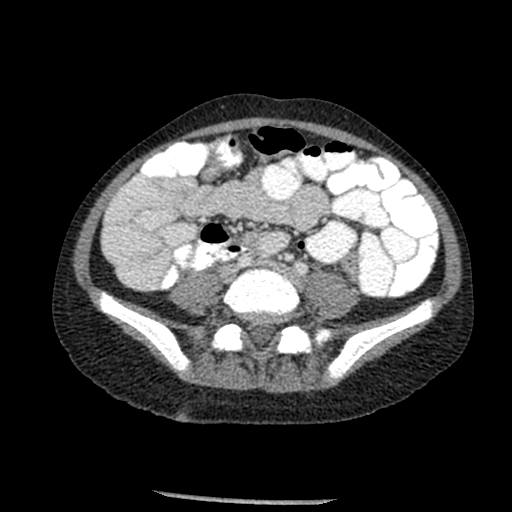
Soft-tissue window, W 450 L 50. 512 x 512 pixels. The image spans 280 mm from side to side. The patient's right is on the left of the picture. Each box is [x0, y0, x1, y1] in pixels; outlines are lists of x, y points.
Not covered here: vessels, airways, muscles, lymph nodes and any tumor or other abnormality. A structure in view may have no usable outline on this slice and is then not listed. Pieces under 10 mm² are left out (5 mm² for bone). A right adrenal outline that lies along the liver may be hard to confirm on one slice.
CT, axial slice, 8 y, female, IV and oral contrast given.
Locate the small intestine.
Outline 262,124 302,128 376,152 393,162 409,178 432,210 439,231 437,257 419,286 398,297 370,295 361,289 360,257 353,242 337,260 325,264 307,252 305,239 291,229 272,225 232,228 219,223 201,226 171,248 163,281 154,289 132,289 118,278 116,270 102,254 100,236 106,209 120,189 135,176 191,176 202,184 219,185 247,164 251,151 246,135 252,127.
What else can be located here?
Large intestine: outline 231,132 237,134 245,152 245,160 238,169 216,182 205,182 189,174 154,176 142,171 145,162 176,141 194,143; outline 212,223 221,224 233,235 241,237 242,243 237,254 230,261 219,267 187,273 170,283 166,283 168,267 174,251 189,241 204,226; outline 350,250 354,250 357,253 358,280 356,283 352,283 346,280 339,272 339,262 343,256
Bones: outline 103,292 125,308 165,326 173,335 181,353 188,360 185,368 178,369 174,367 143,333 118,317 105,312 100,305 100,299; outline 228,324 235,324 241,330 239,332 239,339 241,342 241,347 239,349 227,350 224,348 221,349 215,347 213,345 215,334 219,329; outline 254,270 274,272 285,278 292,285 297,295 298,301 295,306 289,311 282,312 279,310 279,313 263,309 261,311 252,310 245,312 234,310 224,300 224,297 232,283 239,276 247,271; outline 290,326 295,326 299,328 307,335 307,338 309,340 309,351 297,351 293,353 281,352 278,349 278,345 280,343 282,336 282,330; [316, 330, 329, 342]; outline 426,301 431,303 431,315 427,319 380,340 366,350 340,376 331,376 329,370 330,365 339,356 346,342 352,336 393,322 407,315
Skin surface: outline 241,93 320,99 351,110 417,160 437,182 455,210 465,234 471,265 471,333 459,357 404,400 358,418 331,423 187,423 143,411 112,397 75,367 62,346 52,317 54,278 64,237 85,196 121,156 174,118 208,100